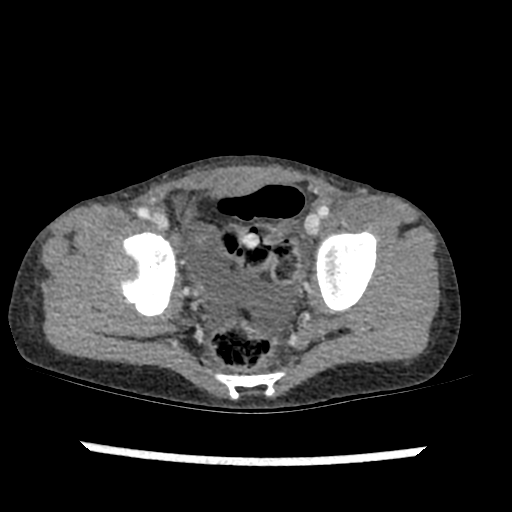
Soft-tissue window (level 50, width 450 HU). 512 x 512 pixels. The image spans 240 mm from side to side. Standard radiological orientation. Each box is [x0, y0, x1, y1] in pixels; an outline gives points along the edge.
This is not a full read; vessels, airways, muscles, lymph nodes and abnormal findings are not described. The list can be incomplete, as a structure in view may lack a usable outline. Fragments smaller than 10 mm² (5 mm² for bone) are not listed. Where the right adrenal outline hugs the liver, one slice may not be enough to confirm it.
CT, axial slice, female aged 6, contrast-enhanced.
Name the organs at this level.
Large intestine and rectum.
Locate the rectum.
Outline 231,318 245,320 276,339 275,354 268,367 254,372 235,372 219,367 210,359 205,345 208,334 216,326.
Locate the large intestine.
Outline 268,182 296,184 307,196 307,204 298,217 274,223 280,231 295,238 299,246 302,270 298,280 291,285 277,284 267,269 256,271 236,263 222,246 222,227 240,221 219,214 215,210 215,201 221,196 244,194.
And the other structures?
Skeleton: outline 145,232 159,235 168,242 175,266 174,281 168,303 161,313 150,316 139,312 135,304 127,300 122,289 122,283 133,281 139,272 137,261 126,252 123,242 131,236; outline 279,372 283,373 283,375 272,384 273,392 270,395 266,393 268,386 264,383 259,383 252,386 236,385 234,387 238,394 236,398 233,398 230,395 229,388 227,385 218,379 216,376 218,374 232,376 250,376 274,374; outline 362,232 370,233 376,240 376,259 371,277 355,303 342,310 333,310 324,301 318,283 316,269 318,251 322,243 332,235
Outer skin contour: outline 228,155 270,156 319,168 395,194 428,217 451,258 460,303 457,338 448,358 433,376 398,391 353,395 310,405 225,409 91,383 40,367 24,356 10,322 10,299 26,252 48,224 69,208 90,198 190,162